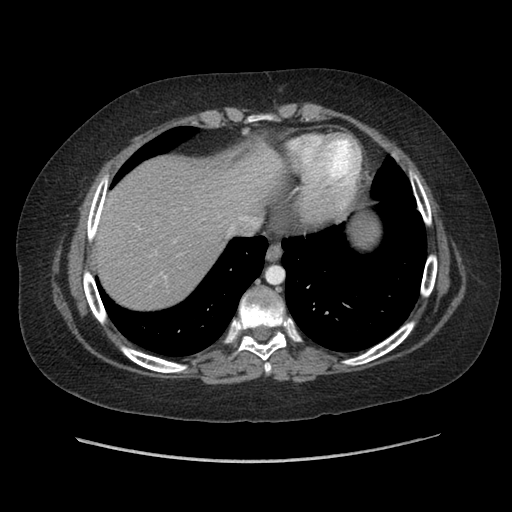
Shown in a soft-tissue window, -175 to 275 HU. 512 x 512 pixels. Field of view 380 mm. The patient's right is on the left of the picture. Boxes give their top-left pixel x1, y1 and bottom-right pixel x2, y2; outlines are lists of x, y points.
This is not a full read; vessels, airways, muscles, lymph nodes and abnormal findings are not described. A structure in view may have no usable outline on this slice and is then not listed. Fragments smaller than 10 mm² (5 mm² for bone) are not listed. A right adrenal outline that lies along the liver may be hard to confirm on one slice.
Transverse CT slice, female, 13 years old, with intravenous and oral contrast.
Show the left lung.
Outline [388, 157, 406, 176, 415, 199, 415, 209, 425, 228, 426, 254, 419, 293, 407, 317, 386, 337, 363, 349, 336, 351, 314, 341, 294, 320, 286, 303, 282, 243, 284, 239, 305, 238, 340, 226, 346, 244, 358, 255, 368, 255, 377, 250, 384, 239, 385, 226, 378, 209, 380, 200, 372, 196, 372, 183].
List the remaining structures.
Liver: outline [252, 133, 273, 142, 288, 175, 287, 183, 267, 211, 259, 230, 250, 235, 231, 237, 196, 285, 179, 301, 151, 310, 133, 309, 117, 301, 105, 288, 96, 264, 98, 227, 114, 188, 138, 166, 163, 154, 210, 157]; x1=347 y1=209 x2=381 y2=253
Right lung: outline [254, 236, 262, 236, 267, 241, 261, 272, 242, 293, 222, 333, 203, 349, 188, 355, 165, 355, 152, 351, 125, 336, 108, 315, 100, 290, 115, 304, 133, 312, 166, 310, 183, 302, 198, 287, 231, 240]; outline [180, 126, 190, 126, 196, 130, 192, 135, 171, 149, 142, 160, 116, 180, 116, 175, 119, 170, 135, 152, 164, 132]
Vertebral canal: x1=253 y1=325 x2=270 y2=340
Esophagus: x1=266 y1=245 x2=282 y2=261
Heart: outline [331, 132, 351, 134, 361, 146, 363, 161, 359, 184, 343, 213, 328, 221, 309, 222, 298, 212, 296, 181, 286, 163, 284, 150, 297, 136]
Bone: outline [86, 273, 88, 273, 92, 277, 103, 306, 105, 315, 102, 321, 100, 321, 95, 316, 88, 303, 84, 291, 84, 277]; outline [104, 180, 107, 181, 107, 185, 105, 189, 105, 197, 102, 210, 100, 213, 95, 233, 90, 238, 88, 236, 87, 227, 88, 217, 98, 186]; outline [123, 348, 140, 352, 149, 356, 153, 356, 180, 366, 184, 366, 184, 368, 178, 371, 169, 372, 156, 371, 136, 363, 126, 355]; outline [243, 301, 244, 304, 248, 307, 250, 307, 253, 304, 258, 306, 260, 309, 264, 310, 278, 310, 281, 308, 281, 323, 275, 325, 265, 325, 261, 323, 255, 326, 242, 326, 233, 339, 227, 340, 230, 332, 230, 327, 233, 322, 235, 321, 237, 323, 238, 322, 240, 325, 242, 324, 240, 308]; outline [279, 332, 283, 335, 285, 345, 283, 347, 278, 347, 275, 349, 265, 359, 263, 359, 253, 351, 239, 348, 245, 336, 249, 336, 259, 345, 266, 345]; x1=248 y1=114 x2=273 y2=121; x1=266 y1=365 x2=269 y2=370; x1=284 y1=319 x2=299 y2=339; outline [408, 324, 412, 324, 412, 327, 408, 334, 389, 351, 363, 363, 352, 365, 345, 362, 346, 360, 357, 358, 365, 354, 373, 347, 380, 344]; outline [411, 173, 418, 178, 428, 201, 430, 210, 430, 221, 428, 223, 425, 221, 418, 207, 418, 202, 413, 191, 410, 179]; x1=421 y1=257 x2=436 y2=295
Body surface (skin): outline [295, 68, 354, 72, 396, 88, 436, 122, 469, 166, 491, 213, 501, 266, 497, 309, 487, 339, 474, 362, 454, 381, 431, 393, 345, 413, 274, 423, 214, 423, 126, 413, 93, 405, 61, 389, 30, 356, 18, 313, 18, 223, 28, 193, 46, 163, 95, 113, 140, 86, 196, 74]